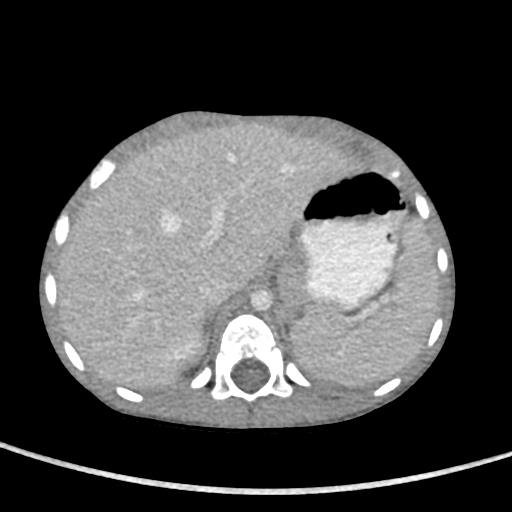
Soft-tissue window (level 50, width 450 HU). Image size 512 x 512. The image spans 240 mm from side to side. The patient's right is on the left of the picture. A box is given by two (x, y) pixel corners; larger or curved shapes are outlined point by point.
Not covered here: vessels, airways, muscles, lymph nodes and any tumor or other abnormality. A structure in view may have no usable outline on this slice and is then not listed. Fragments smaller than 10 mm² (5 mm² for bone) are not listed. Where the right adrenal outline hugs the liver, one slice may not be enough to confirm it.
Transverse CT slice, 5-year-old boy, with contrast.
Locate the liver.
Outline (234, 121) (264, 122) (337, 136) (365, 150) (372, 161) (363, 169) (342, 174) (315, 188) (305, 199) (285, 238) (262, 266) (222, 301) (201, 327) (171, 336) (164, 348) (164, 356) (171, 367) (180, 371) (172, 383) (145, 390) (114, 385) (92, 371) (60, 331) (58, 279) (74, 218) (92, 194) (142, 148) (173, 134).
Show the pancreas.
Outline (295, 241) (299, 245) (302, 252) (302, 280) (303, 288) (307, 297) (307, 302) (302, 305) (291, 305) (286, 303) (278, 292) (276, 279) (278, 266) (288, 249).
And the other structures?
- Spinal canal: outline (245, 358) (254, 358) (263, 362) (270, 371) (270, 376) (265, 384) (257, 391) (252, 393) (245, 392) (240, 389) (234, 383) (231, 377) (231, 369) (234, 364)
- Spleen: outline (412, 214) (423, 220) (437, 249) (438, 311) (427, 338) (405, 367) (378, 385) (352, 387) (337, 381) (311, 378) (292, 348) (291, 326) (302, 317) (304, 307) (310, 304) (329, 305) (355, 321) (367, 318) (386, 304) (392, 293) (396, 262) (403, 252) (402, 231)
- Stomach: outline (370, 169) (384, 173) (399, 185) (409, 200) (409, 211) (400, 233) (402, 251) (395, 259) (390, 282) (366, 305) (345, 314) (328, 303) (314, 302) (309, 298) (304, 281) (304, 254) (292, 227) (313, 191) (341, 176)
- Right adrenal gland: (203, 316)-(214, 355)
- Right kidney: outline (195, 330) (201, 330) (202, 332) (202, 348) (199, 357) (187, 368) (180, 369) (174, 367) (168, 361) (165, 352) (170, 340) (175, 335)
- Bones: (45, 275)-(56, 304); (55, 216)-(68, 244); (64, 342)-(83, 370); (90, 160)-(114, 188); (116, 388)-(142, 401); (191, 368)-(210, 388); outline (244, 315) (261, 320) (269, 328) (275, 342) (274, 346) (281, 353) (282, 376) (291, 387) (289, 395) (283, 397) (269, 393) (259, 395) (249, 401) (233, 395) (223, 399) (213, 397) (211, 393) (216, 385) (216, 357) (220, 351) (222, 335) (232, 320) with a hole (252, 355) (267, 365) (270, 378) (257, 392) (246, 394) (234, 384) (229, 373) (239, 359); (286, 363)-(309, 386); (374, 378)-(400, 395); (415, 195)-(429, 218); (428, 319)-(442, 345); (438, 248)-(447, 271)
- Skin surface: outline (192, 110) (334, 118) (384, 142) (413, 172) (435, 206) (447, 234) (453, 257) (455, 297) (449, 329) (438, 354) (424, 373) (399, 396) (359, 417) (326, 425) (237, 431) (186, 429) (126, 415) (108, 407) (64, 366) (48, 337) (39, 300) (42, 255) (52, 224) (80, 182) (115, 144) (156, 120)